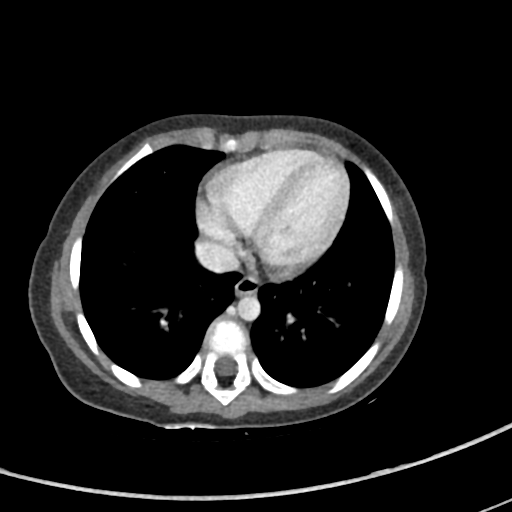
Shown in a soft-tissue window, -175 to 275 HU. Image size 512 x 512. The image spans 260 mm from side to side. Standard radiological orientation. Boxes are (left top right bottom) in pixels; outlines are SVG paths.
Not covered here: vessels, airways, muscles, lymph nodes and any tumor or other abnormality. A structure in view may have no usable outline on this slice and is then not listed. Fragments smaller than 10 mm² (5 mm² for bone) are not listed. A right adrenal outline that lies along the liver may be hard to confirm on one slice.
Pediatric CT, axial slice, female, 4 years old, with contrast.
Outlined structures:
[{"structure": "spinal canal", "location": ["(215 358 235 375)"]},
{"structure": "right lung", "location": ["outline M170 146H188L223 155L197 182L193 200L197 231L191 241V259L199 269L214 276L236 272L240 277L233 285L231 301L205 328L190 363L171 377L154 379L142 377L119 365L100 346L82 305L80 266L86 228L104 193L137 162Z with a hole M165 303L172 306L168 313V334L153 327L158 316L147 311Z with a hole M181 307L184 317L178 323L175 316Z"]},
{"structure": "left lung", "location": ["outline M347 162L364 174L391 230L393 277L385 313L371 344L340 375L310 387L288 385L266 372L252 346L250 332L262 311L258 291L265 284L292 281L315 264L332 245L344 223L350 202Z"]},
{"structure": "heart", "location": ["outline M291 148L327 154L336 159L345 171L347 204L331 241L307 267L282 281H271L239 269L215 272L205 267L197 254L199 227L196 217L198 191L205 175L233 158Z"]},
{"structure": "esophagus", "location": ["(235 276 257 297)"]},
{"structure": "skeleton", "location": ["(69 239 80 287)", "(78 314 97 353)", "(111 365 140 387)", "outline M146 144L151 148V151L136 160L120 173H118L121 168Z", "(177 356 200 383)", "outline M223 321L233 322L242 332L245 340L242 351L245 355L249 372V383L225 405L210 393L202 383V372L206 358L208 354L214 350L211 347L210 339L214 334L216 324Z with a hole M224 352L230 353L238 363V373L234 380V390H217L215 388L216 379L213 372V363L217 354Z", "(226 140 235 149)", "outline M254 359L257 360L261 368L268 376L277 382L294 389L295 391L283 394L276 393L265 388L255 377L252 371V363Z", "outline M376 344V352L363 370L341 389L331 392L330 391L339 379Z", "outline M366 171H368L374 176L383 188L391 207V219L388 217Z", "outline M398 269L401 270L402 273V290L400 301L395 315L392 320L388 322L386 319V312L390 299L394 277Z"]},
{"structure": "outer skin contour", "location": ["outline M193 113L303 115L338 123L374 146L405 184L417 210L425 240L426 296L423 312L413 339L396 367L371 394L351 407L322 419L283 427L168 429L92 407L74 396L58 377L38 337L28 304V284L34 257L58 204L79 174L112 144L155 120Z"]}]